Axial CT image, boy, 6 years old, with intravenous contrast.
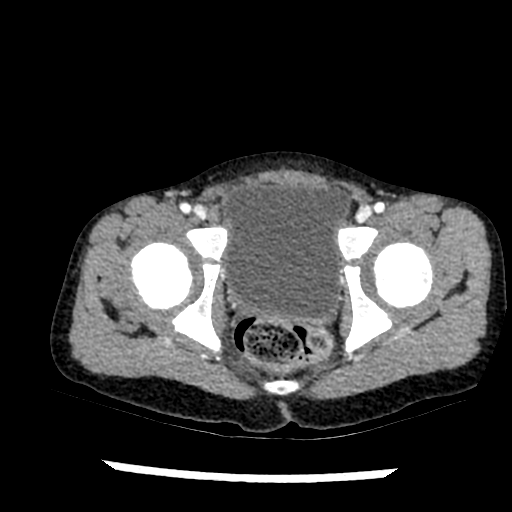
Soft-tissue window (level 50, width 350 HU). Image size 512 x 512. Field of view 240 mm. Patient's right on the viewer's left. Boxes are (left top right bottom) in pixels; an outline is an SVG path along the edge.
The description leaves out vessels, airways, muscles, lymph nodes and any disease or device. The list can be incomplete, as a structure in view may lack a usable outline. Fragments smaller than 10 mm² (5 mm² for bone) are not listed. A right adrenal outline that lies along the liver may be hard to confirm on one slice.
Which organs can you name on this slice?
Urinary bladder, rectum, right femoral head and left femoral head.
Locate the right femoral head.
Outline M156 243H167L177 248L185 257L189 267V289L181 301L169 307L158 308L148 305L137 294L131 282L130 267L135 255L144 247Z.
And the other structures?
Urinary bladder: outline M246 183L335 185L346 191L349 206L337 229L341 284L336 313L331 321L318 323L265 315L244 309L228 297L221 267L227 243L221 201L228 189Z
Rectum: outline M239 312L325 326L335 336L333 352L323 361L286 372L254 367L235 353L230 342V325Z
Left femoral head: outline M400 242L410 243L421 248L426 254L431 268L429 291L420 301L409 306H398L386 301L380 295L375 280L376 258L391 244Z
Other bones: outline M205 263L212 265L218 264L220 270L215 281L211 303V324L219 340V348L217 350L177 331L172 322L180 312L196 301L201 295L204 288L202 266Z; (186 227 226 260); (266 381 297 393); (338 227 377 260); outline M346 266L359 267V279L362 291L387 314V317L391 321V326L388 329L350 352L346 350V340L350 333L353 314L349 288L344 272Z
Skin surface: outline M273 151L322 156L386 182L461 200L488 218L501 245L509 295L491 353L479 377L469 388L350 427L323 431L285 428L256 433L228 425L177 419L134 407L76 383L59 369L51 349L52 319L70 255L86 224L103 209L130 196L181 182L234 158Z